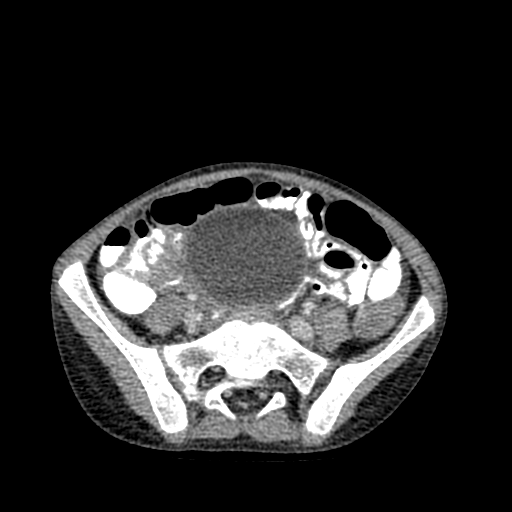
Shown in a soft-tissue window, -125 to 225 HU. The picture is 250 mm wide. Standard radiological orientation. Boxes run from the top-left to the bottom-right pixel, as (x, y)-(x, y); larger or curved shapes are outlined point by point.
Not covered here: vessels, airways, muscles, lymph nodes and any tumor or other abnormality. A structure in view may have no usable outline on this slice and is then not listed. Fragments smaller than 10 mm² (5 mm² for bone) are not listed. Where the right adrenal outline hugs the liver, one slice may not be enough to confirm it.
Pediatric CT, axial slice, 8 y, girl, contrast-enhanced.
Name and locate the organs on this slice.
Small intestine at outline (144, 214) (160, 228) (184, 232) (181, 257) (190, 281) (190, 290) (162, 293) (156, 285) (135, 280) (123, 273) (120, 261) (135, 238) (132, 221); outline (263, 180) (301, 186) (325, 196) (319, 213) (323, 233) (367, 260) (379, 264) (396, 248) (400, 255) (400, 277) (396, 290) (384, 297) (366, 299) (355, 306) (307, 290) (310, 258) (302, 223) (290, 209) (258, 203) (256, 187); 24.8 cm². Large intestine: outline (121, 223) (126, 223) (131, 229) (132, 240) (118, 258) (117, 269) (120, 275) (129, 282) (152, 287) (158, 294) (156, 300) (137, 316) (123, 313) (112, 306) (98, 282) (97, 260) (100, 243) (112, 227); outline (238, 175) (248, 176) (254, 185) (251, 198) (246, 203) (212, 209) (190, 224) (176, 227) (164, 227) (153, 221) (150, 216) (148, 204) (159, 196); outline (331, 197) (347, 198) (360, 204) (384, 225) (393, 243) (386, 257) (374, 262) (359, 250) (330, 237) (326, 233) (323, 213); outline (406, 281) (408, 281) (408, 288) (405, 307) (401, 318) (395, 326) (388, 332) (377, 337) (367, 339) (358, 337) (354, 332) (354, 316) (358, 308) (365, 302) (380, 302) (393, 297); 25.4 cm². Urinary bladder at outline (240, 207) (282, 210) (297, 219) (306, 250) (306, 266) (297, 288) (282, 301) (227, 307) (209, 296) (188, 269) (184, 241) (190, 229) (214, 212); 24.1 cm². Bones: outline (77, 261) (82, 265) (96, 302) (118, 333) (137, 346) (155, 348) (168, 382) (185, 406) (187, 423) (183, 429) (169, 432) (161, 427) (147, 392) (130, 362) (58, 283) (64, 271); outline (233, 320) (241, 320) (248, 325) (256, 322) (276, 325) (302, 347) (323, 358) (326, 365) (314, 378) (309, 391) (303, 393) (281, 369) (270, 369) (259, 378) (248, 379) (231, 376) (222, 365) (214, 364) (207, 365) (197, 375) (195, 383) (189, 384) (197, 392) (195, 399) (189, 399) (184, 392) (185, 384) (167, 364) (164, 348) (197, 340); outline (224, 382) (234, 384) (222, 390) (219, 394) (223, 403) (234, 415) (234, 417) (232, 418) (214, 407) (209, 408) (205, 404) (205, 397) (207, 393) (211, 389); (259, 392)-(284, 415); outline (422, 297) (427, 300) (432, 309) (434, 320) (374, 368) (354, 388) (342, 404) (328, 431) (321, 434) (308, 430) (306, 421) (309, 411) (330, 383) (336, 370) (346, 364) (371, 359) (384, 350) (402, 329). Skin surface at outline (244, 162) (281, 164) (323, 175) (342, 184) (411, 232) (431, 256) (445, 288) (446, 318) (437, 346) (419, 381) (397, 409) (368, 434) (338, 449) (293, 455) (169, 452) (121, 441) (89, 418) (66, 377) (51, 317) (50, 281) (54, 265) (73, 241) (131, 200) (192, 170).